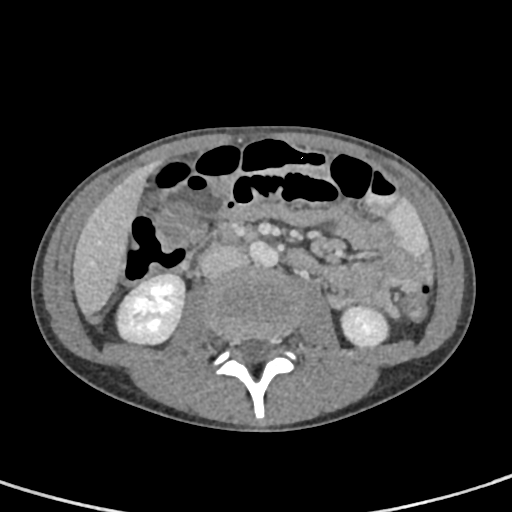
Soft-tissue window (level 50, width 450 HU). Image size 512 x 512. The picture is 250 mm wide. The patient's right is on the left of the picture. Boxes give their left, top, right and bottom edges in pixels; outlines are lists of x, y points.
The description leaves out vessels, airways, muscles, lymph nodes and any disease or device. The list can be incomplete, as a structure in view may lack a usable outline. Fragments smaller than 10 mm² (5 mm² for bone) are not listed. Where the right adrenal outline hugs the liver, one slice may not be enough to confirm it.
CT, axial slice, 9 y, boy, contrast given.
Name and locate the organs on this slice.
- Liver: outline (156, 160) (161, 161) (147, 175) (129, 224) (113, 290) (99, 309) (85, 313) (78, 301) (73, 273) (81, 232) (95, 209) (118, 185); area 13.3 cm²
- Gallbladder: left=142, top=191, right=159, bottom=208
- Duodenum: outline (214, 230) (220, 230) (233, 234) (241, 239) (242, 244) (212, 245) (205, 250) (201, 255) (199, 259) (199, 270) (196, 273) (189, 272) (188, 265) (193, 251); area 1.9 cm²
- Small bowel: outline (266, 137) (279, 138) (299, 148) (340, 152) (364, 160) (381, 171) (415, 208) (431, 248) (434, 278) (432, 283) (423, 282) (414, 290) (403, 290) (397, 286) (389, 288) (389, 299) (398, 309) (399, 318) (392, 319) (368, 303) (334, 308) (305, 268) (295, 268) (282, 259) (285, 250) (297, 247) (305, 249) (320, 263) (355, 264) (382, 260) (384, 253) (380, 249) (356, 249) (346, 239) (329, 234) (322, 227) (298, 226) (278, 219) (211, 221) (194, 203) (184, 199) (162, 201) (155, 189) (146, 187) (149, 176) (166, 159) (189, 160) (208, 148) with a hole (293, 201) (307, 202) (310, 207) (303, 211) (290, 211) (287, 205) with a hole (353, 201) (365, 203) (380, 219) (370, 222) (358, 217) (349, 206); area 57.8 cm²
- Large bowel: outline (172, 201) (183, 201) (199, 209) (207, 220) (206, 234) (192, 248) (181, 272) (155, 273) (134, 286) (125, 284) (121, 279) (121, 272) (136, 212) (141, 208) (154, 210); left=400, top=284, right=429, bottom=322; area 13.9 cm²
- Right kidney: outline (163, 273) (178, 276) (185, 287) (183, 307) (177, 325) (166, 339) (158, 343) (142, 344) (126, 340) (120, 334) (117, 325) (117, 314) (122, 302) (135, 287); area 8.9 cm²
- Left kidney: left=342, top=306, right=389, bottom=346; area 3.7 cm²
- Bone: left=215, top=352, right=229, bottom=364; outline (277, 357) (287, 359) (293, 365) (293, 368) (288, 372) (277, 373) (270, 380) (263, 393) (264, 414) (263, 417) (258, 418) (256, 417) (254, 411) (254, 402) (252, 396) (245, 384) (234, 375) (216, 372) (226, 362) (235, 360) (245, 367) (252, 380) (257, 383) (261, 379) (267, 363)
- Body surface (skin): outline (292, 126) (328, 130) (380, 146) (418, 169) (448, 203) (471, 253) (475, 298) (467, 329) (447, 360) (415, 386) (374, 407) (314, 427) (271, 432) (217, 429) (171, 419) (111, 397) (71, 372) (46, 343) (34, 315) (31, 293) (32, 269) (39, 244) (51, 219) (69, 194) (108, 162) (173, 134) (206, 128)